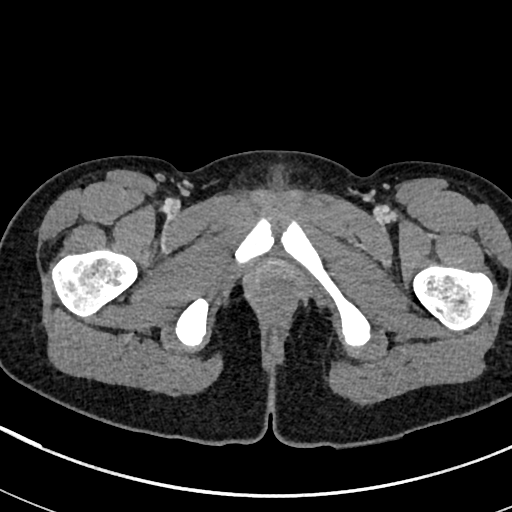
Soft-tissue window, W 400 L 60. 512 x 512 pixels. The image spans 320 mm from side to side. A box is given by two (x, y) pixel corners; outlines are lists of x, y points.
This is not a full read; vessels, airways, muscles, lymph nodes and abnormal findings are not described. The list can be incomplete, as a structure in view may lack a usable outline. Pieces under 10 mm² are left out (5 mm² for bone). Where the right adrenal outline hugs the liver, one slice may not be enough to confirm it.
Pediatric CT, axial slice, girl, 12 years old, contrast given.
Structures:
Right proximal femur: outline (95, 250) (108, 250) (128, 256) (137, 267) (137, 276) (130, 285) (93, 314) (82, 317) (63, 304) (54, 288) (51, 271) (68, 254) (82, 254)
Left proximal femur: outline (430, 266) (481, 272) (489, 278) (492, 285) (491, 298) (485, 312) (475, 324) (465, 329) (452, 330) (421, 303) (414, 292) (412, 280) (417, 272)
Other bones: outline (199, 298) (205, 300) (208, 305) (205, 333) (198, 344) (194, 346) (189, 346) (183, 343) (177, 336) (177, 322) (183, 312); outline (263, 218) (270, 225) (271, 236) (273, 238) (272, 245) (267, 251) (252, 257) (247, 261) (239, 262) (235, 255) (236, 250) (259, 221); outline (293, 221) (299, 226) (317, 253) (328, 277) (343, 297) (366, 319) (369, 325) (370, 336) (365, 343) (354, 346) (346, 342) (342, 332) (341, 316) (334, 299) (320, 281) (285, 249) (281, 239)
Outer skin contour: outline (253, 150) (308, 152) (360, 174) (403, 161) (448, 164) (473, 172) (509, 194) (510, 401) (471, 417) (361, 447) (303, 449) (271, 435) (243, 445) (209, 446) (129, 433) (103, 425) (31, 393) (1, 371) (1, 231) (35, 190) (61, 171) (99, 158) (149, 156) (186, 170)